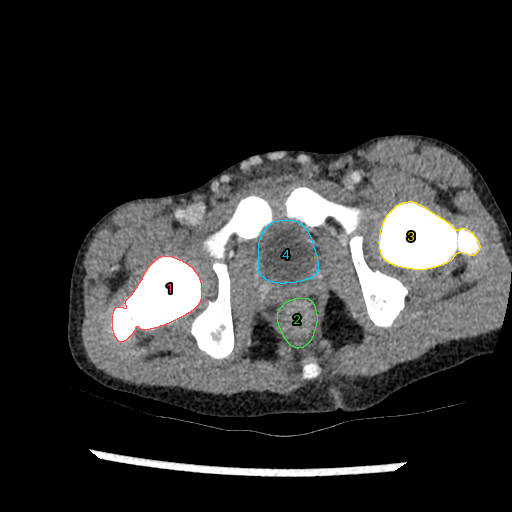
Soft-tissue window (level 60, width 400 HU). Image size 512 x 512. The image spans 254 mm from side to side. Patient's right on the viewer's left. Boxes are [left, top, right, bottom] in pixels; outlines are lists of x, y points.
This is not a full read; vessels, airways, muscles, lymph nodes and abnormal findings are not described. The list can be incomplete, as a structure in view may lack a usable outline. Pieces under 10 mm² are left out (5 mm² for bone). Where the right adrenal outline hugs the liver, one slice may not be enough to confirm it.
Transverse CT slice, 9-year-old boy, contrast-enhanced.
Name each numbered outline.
1: right proximal femur
2: rectum
3: left proximal femur
4: urinary bladder
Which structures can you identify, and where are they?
[{"structure": "right proximal femur", "location": ["outline 164,255 182,260 197,273 201,282 199,304 185,315 164,325 144,330 137,326 126,340 118,341 112,330 114,308 126,307 125,300 137,286 147,267 156,258"]},
{"structure": "urinary bladder", "location": ["outline 279,220 298,221 308,231 318,261 318,271 312,277 296,282 280,283 268,281 258,272 260,236 271,222"]},
{"structure": "rectum", "location": ["[277, 298, 317, 348]"]},
{"structure": "left proximal femur", "location": ["outline 408,201 420,204 457,230 465,228 472,232 479,242 479,250 474,255 459,252 446,263 426,269 406,268 386,261 380,253 378,243 382,223 396,205"]},
{"structure": "other bones", "location": ["outline 215,263 225,265 230,280 230,310 234,346 230,353 222,358 212,357 202,350 191,332 192,324 196,318 207,308 210,302 217,299 218,277 213,268", "outline 250,196 261,198 267,203 271,210 271,221 264,225 259,233 252,238 243,238 236,232 232,232 223,246 222,257 216,257 211,254 206,242 230,221 239,203", "outline 302,187 315,192 329,202 357,210 359,212 355,228 348,233 343,225 332,215 326,216 322,223 315,226 310,226 295,217 289,217 287,215 285,203 295,189", "[304, 364, 317, 377]", "outline 355,236 362,238 362,253 367,266 373,272 378,271 398,280 407,290 404,296 403,308 388,326 376,325 368,315 359,278 352,260 350,241"]},
{"structure": "outer skin contour", "location": ["outline 394,135 424,136 459,151 479,172 510,223 510,302 497,337 486,352 420,379 364,410 251,418 211,417 116,391 95,381 77,364 68,339 72,272 85,237 110,211 133,200 185,192 257,154 279,150 338,152 375,138"]}]